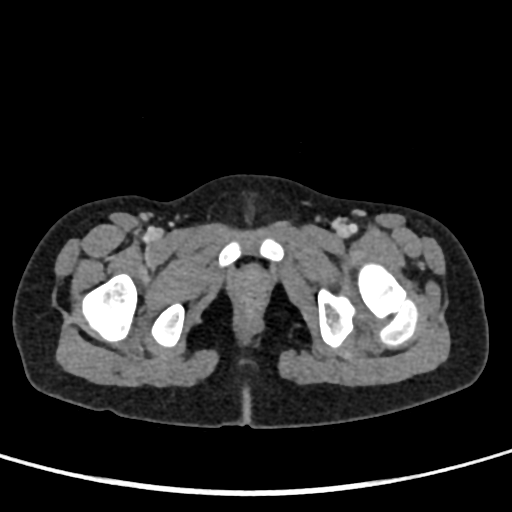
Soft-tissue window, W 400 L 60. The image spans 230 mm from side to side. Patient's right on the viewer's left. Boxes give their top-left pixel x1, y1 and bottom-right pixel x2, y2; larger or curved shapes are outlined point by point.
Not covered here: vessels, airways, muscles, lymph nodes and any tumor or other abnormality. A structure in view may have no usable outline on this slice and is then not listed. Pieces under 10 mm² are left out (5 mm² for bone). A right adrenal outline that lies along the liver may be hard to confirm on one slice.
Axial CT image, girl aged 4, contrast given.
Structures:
The upper right femur is at outline [118, 274, 126, 274, 131, 278, 136, 288, 137, 297, 126, 336, 122, 339, 111, 341, 99, 334, 88, 323, 82, 310, 82, 304, 85, 297, 92, 290]. The upper left femur is at outline [367, 261, 374, 261, 382, 265, 404, 289, 418, 309, 417, 323, 413, 335, 400, 344, 389, 345, 380, 337, 381, 329, 396, 314, 390, 313, 383, 318, 378, 317, 368, 308, 360, 295, 357, 282, 358, 274]. Remaining bones at outline [177, 303, 183, 308, 184, 311, 181, 332, 179, 338, 174, 345, 164, 346, 160, 344, 152, 335, 152, 327, 155, 321, 165, 310]; x1=219 y1=242 x2=240 y2=265; x1=260 y1=239 x2=283 y2=260; outline [322, 289, 336, 297, 342, 296, 346, 298, 354, 309, 354, 313, 351, 317, 351, 331, 336, 347, 326, 343, 320, 331, 318, 294]. Body surface (skin): outline [236, 174, 276, 176, 333, 196, 398, 204, 427, 214, 445, 226, 467, 254, 485, 303, 488, 352, 477, 378, 457, 393, 388, 418, 331, 429, 289, 432, 239, 427, 211, 431, 154, 427, 106, 413, 81, 410, 39, 391, 29, 380, 20, 360, 12, 318, 20, 279, 46, 232, 71, 210, 95, 200, 122, 195, 172, 198, 217, 178].